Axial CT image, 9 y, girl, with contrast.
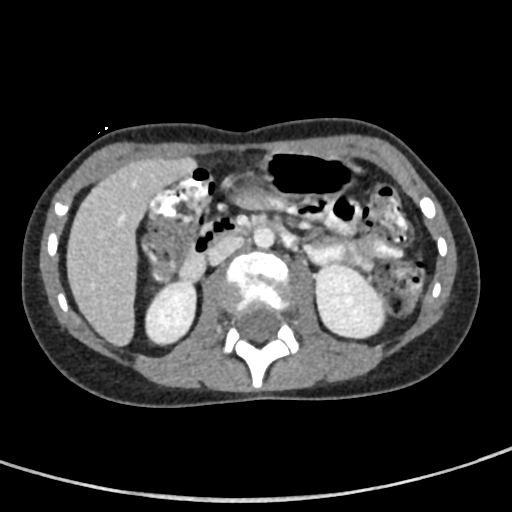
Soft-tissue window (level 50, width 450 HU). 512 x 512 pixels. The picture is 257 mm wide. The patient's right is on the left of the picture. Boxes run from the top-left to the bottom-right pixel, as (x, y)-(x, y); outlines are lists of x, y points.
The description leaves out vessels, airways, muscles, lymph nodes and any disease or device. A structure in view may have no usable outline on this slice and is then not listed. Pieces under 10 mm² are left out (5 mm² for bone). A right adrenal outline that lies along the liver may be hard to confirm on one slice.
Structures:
- Liver: outline (174, 157) (191, 158) (195, 167) (151, 197) (135, 228) (134, 328) (131, 340) (119, 346) (94, 328) (72, 294) (67, 271) (71, 228) (84, 199) (111, 172) (141, 159); 29.4 cm²
- Stomach: outline (275, 149) (341, 158) (352, 166) (354, 176) (345, 188) (336, 193) (290, 197) (281, 195) (267, 185) (262, 175) (263, 159) (268, 152); 9.1 cm²
- Duodenum: outline (221, 214) (230, 214) (235, 222) (241, 227) (250, 227) (249, 233) (247, 235) (228, 234) (219, 239) (208, 251) (205, 271) (201, 278) (195, 283) (186, 279) (178, 279) (180, 268) (188, 253) (192, 239) (208, 221); outline (270, 220) (275, 220) (279, 222) (298, 237) (300, 240) (299, 243) (295, 243) (290, 248) (287, 248) (280, 237) (272, 229) (265, 225) (266, 222); 5.8 cm²
- Small intestine: outline (252, 177) (261, 178) (270, 191) (286, 198) (351, 195) (361, 207) (356, 233) (360, 237) (379, 238) (403, 250) (403, 255) (400, 258) (378, 259) (368, 274) (340, 262) (329, 262) (320, 267) (314, 265) (306, 254) (304, 244) (326, 236) (330, 230) (303, 216) (276, 210) (247, 209) (231, 202) (227, 197) (228, 191); 15.2 cm²
- Large intestine: outline (197, 167) (207, 168) (216, 182) (210, 207) (211, 216) (190, 240) (177, 277) (148, 295) (144, 288) (148, 260) (141, 248) (141, 237) (148, 219) (150, 202) (162, 189); outline (381, 182) (387, 182) (394, 188) (403, 210) (413, 226) (414, 241) (405, 249) (379, 237) (373, 235) (362, 236) (358, 233) (362, 206) (369, 199) (372, 189); outline (386, 258) (420, 260) (425, 266) (425, 280) (417, 304) (413, 311) (403, 318) (395, 317) (388, 312) (383, 299) (373, 283) (372, 272) (376, 263); 26.4 cm²
- Right kidney: outline (177, 281) (190, 282) (195, 289) (196, 304) (193, 319) (188, 330) (179, 339) (166, 344) (158, 344) (152, 341) (146, 333) (146, 312) (157, 293) (167, 285); 6.4 cm²
- Left kidney: outline (332, 263) (355, 270) (379, 295) (386, 315) (381, 329) (374, 335) (362, 338) (341, 336) (330, 331) (322, 321) (316, 299) (316, 278) (321, 268); 10.2 cm²
- Bones: (48, 235)-(57, 254); (55, 204)-(66, 215); (58, 295)-(67, 309); outline (283, 326) (290, 329) (297, 343) (297, 349) (294, 352) (290, 352) (270, 362) (263, 373) (261, 384) (256, 387) (252, 382) (251, 371) (246, 361) (235, 350) (232, 349) (227, 351) (225, 349) (228, 333) (231, 330) (235, 330) (241, 340) (259, 350) (275, 340) (278, 337) (278, 332); outline (255, 253) (272, 254) (281, 260) (287, 269) (287, 277) (284, 281) (277, 281) (261, 274) (257, 276) (260, 281) (275, 290) (284, 304) (281, 308) (275, 308) (258, 299) (250, 301) (241, 308) (239, 307) (243, 296) (240, 287) (228, 279) (228, 270) (237, 257); (420, 198)-(435, 217); (433, 285)-(439, 295); (438, 238)-(446, 254)
- Skin surface: outline (309, 118) (350, 118) (387, 130) (423, 161) (459, 206) (477, 252) (479, 297) (472, 323) (448, 361) (416, 383) (375, 395) (345, 399) (262, 399) (190, 407) (142, 407) (118, 403) (83, 389) (62, 374) (41, 348) (26, 317) (22, 300) (22, 250) (34, 207) (63, 167) (96, 139) (130, 126) (193, 123) (245, 130)